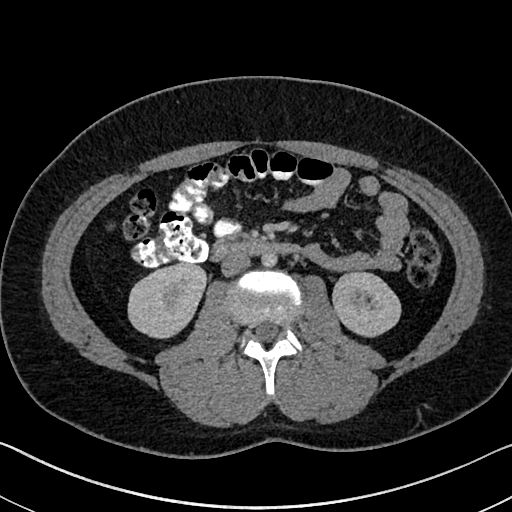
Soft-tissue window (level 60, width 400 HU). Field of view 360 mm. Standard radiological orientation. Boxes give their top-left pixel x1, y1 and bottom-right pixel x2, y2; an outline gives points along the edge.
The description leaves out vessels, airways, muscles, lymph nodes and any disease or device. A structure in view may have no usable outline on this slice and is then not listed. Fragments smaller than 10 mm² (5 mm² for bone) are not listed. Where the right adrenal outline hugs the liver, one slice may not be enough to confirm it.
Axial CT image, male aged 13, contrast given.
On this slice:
Spinal canal: x1=256 y1=322 x2=278 y2=342
Duodenum: outline [233, 233, 245, 233, 259, 241, 285, 242, 295, 244, 299, 246, 301, 250, 296, 253, 269, 253, 259, 256, 253, 256, 241, 250, 231, 250, 220, 259, 211, 261, 209, 254, 215, 241, 223, 236]
Small intestine: outline [254, 147, 268, 153, 280, 149, 324, 160, 337, 168, 347, 169, 351, 180, 335, 207, 316, 212, 295, 212, 283, 210, 282, 203, 289, 198, 303, 197, 315, 189, 299, 180, 295, 173, 283, 181, 270, 173, 253, 182, 232, 177, 220, 190, 210, 189, 204, 197, 218, 216, 237, 218, 244, 225, 241, 230, 219, 237, 214, 235, 211, 225, 204, 228, 188, 213, 168, 208, 170, 195, 184, 181, 184, 171, 188, 167, 206, 160, 223, 166, 230, 155, 245, 155]; outline [369, 175, 377, 178, 383, 191, 399, 193, 407, 200, 407, 218, 410, 229, 401, 249, 396, 254, 402, 259, 401, 270, 393, 272, 383, 269, 364, 269, 335, 272, 304, 257, 301, 252, 311, 242, 317, 242, 321, 250, 335, 258, 355, 251, 374, 257, 381, 254, 378, 242, 380, 232, 375, 221, 383, 213, 382, 206, 377, 195, 372, 197, 367, 195, 358, 184, 360, 178]
Large intestine: x1=104 y1=218 x2=117 y2=233; outline [141, 186, 153, 187, 158, 196, 158, 203, 149, 223, 151, 230, 154, 233, 156, 231, 159, 217, 165, 211, 186, 214, 192, 220, 192, 233, 208, 245, 208, 257, 205, 261, 180, 260, 149, 269, 138, 265, 132, 259, 130, 243, 122, 234, 122, 223, 129, 213, 129, 203, 133, 194]; x1=406 y1=228 x2=442 y2=289
Right kidney: outline [184, 262, 198, 265, 206, 275, 206, 284, 193, 317, 183, 330, 172, 337, 157, 339, 142, 333, 132, 325, 128, 317, 128, 301, 133, 286, 156, 270]
Left kidney: outline [356, 271, 367, 271, 377, 275, 395, 293, 401, 305, 398, 322, 374, 338, 363, 337, 346, 328, 336, 315, 332, 303, 332, 292, 338, 278, 342, 274]
Bones: outline [251, 272, 279, 272, 288, 276, 297, 286, 299, 291, 299, 302, 296, 303, 294, 299, 287, 292, 284, 291, 276, 293, 269, 291, 254, 291, 240, 286, 240, 279, 244, 275]; outline [289, 332, 295, 337, 300, 347, 294, 353, 282, 355, 277, 360, 273, 373, 273, 391, 272, 393, 269, 393, 266, 390, 266, 380, 261, 363, 256, 358, 248, 355, 245, 352, 245, 348, 250, 341, 254, 341, 258, 343, 263, 350, 269, 351, 279, 341, 284, 340]
Skin surface: outline [231, 76, 323, 80, 379, 94, 441, 127, 486, 170, 511, 209, 511, 375, 486, 402, 429, 433, 376, 449, 324, 451, 272, 442, 219, 457, 178, 459, 134, 451, 93, 437, 53, 416, 28, 394, 14, 371, 0, 333, 1, 249, 28, 189, 76, 136, 120, 106, 172, 86]